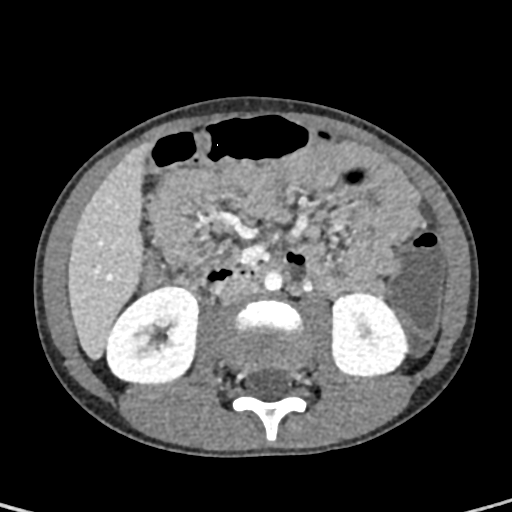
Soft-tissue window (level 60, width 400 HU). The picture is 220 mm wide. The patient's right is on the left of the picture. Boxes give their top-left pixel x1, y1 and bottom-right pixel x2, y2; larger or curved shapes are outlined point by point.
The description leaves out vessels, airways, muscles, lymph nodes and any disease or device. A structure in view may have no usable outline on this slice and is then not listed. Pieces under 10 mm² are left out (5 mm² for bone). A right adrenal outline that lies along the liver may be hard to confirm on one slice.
Pediatric CT, axial slice, male, 6 years old, contrast given.
Outlined structures:
- Liver: outline [145, 143, 149, 146, 143, 161, 141, 184, 139, 276, 111, 323, 101, 353, 92, 359, 78, 337, 69, 298, 69, 265, 74, 236, 84, 210, 101, 184, 126, 155]
- Duodenum: outline [272, 258, 277, 260, 277, 265, 269, 269, 261, 278, 249, 279, 235, 277, 222, 283, 216, 289, 214, 301, 211, 304, 198, 300, 188, 286, 194, 278, 201, 276, 212, 267, 220, 265, 251, 267, 262, 264]
- Small intestine: outline [344, 139, 355, 140, 388, 157, 420, 195, 420, 222, 401, 243, 392, 246, 394, 265, 391, 271, 376, 276, 383, 282, 386, 293, 344, 290, 322, 296, 316, 292, 309, 277, 300, 286, 286, 279, 281, 254, 287, 247, 296, 248, 302, 243, 306, 228, 323, 205, 312, 191, 294, 184, 283, 189, 281, 199, 293, 213, 290, 223, 253, 216, 242, 207, 230, 208, 221, 201, 196, 211, 191, 217, 200, 243, 198, 250, 205, 258, 203, 264, 183, 269, 162, 255, 150, 224, 148, 204, 159, 179, 166, 172, 181, 167, 211, 167, 230, 162, 274, 164, 312, 146, 336, 144]
- Large intestine: x1=139 y1=248 x2=167 y2=294; outline [262, 113, 281, 114, 311, 129, 327, 130, 334, 139, 313, 143, 278, 161, 186, 163, 154, 174, 150, 171, 150, 147, 160, 136, 179, 130, 196, 130, 230, 116]; outline [424, 229, 434, 231, 441, 240, 444, 270, 437, 330, 427, 349, 416, 356, 409, 352, 404, 328, 390, 302, 388, 278, 396, 267, 396, 257, 401, 247]
- Right kidney: outline [168, 286, 187, 290, 197, 303, 195, 348, 190, 364, 180, 375, 163, 382, 120, 379, 110, 370, 105, 353, 115, 323, 139, 298]
- Left kidney: outline [356, 293, 368, 294, 383, 301, 403, 330, 406, 340, 405, 354, 397, 366, 385, 373, 347, 373, 335, 361, 332, 345, 333, 305, 341, 296]
- Bones: outline [239, 397, 252, 397, 262, 402, 268, 403, 277, 402, 287, 397, 298, 397, 302, 399, 306, 404, 303, 411, 292, 410, 287, 412, 277, 424, 275, 439, 269, 440, 266, 436, 266, 428, 262, 420, 254, 411, 250, 409, 240, 411, 234, 409, 233, 402]; x1=238 y1=300 x2=300 y2=330
- Skin surface: outline [236, 97, 320, 104, 378, 126, 405, 143, 434, 168, 451, 189, 469, 224, 477, 253, 479, 287, 476, 319, 467, 352, 449, 383, 427, 406, 400, 425, 363, 443, 313, 454, 255, 457, 208, 457, 159, 449, 114, 431, 87, 412, 61, 384, 44, 353, 34, 311, 34, 263, 46, 219, 68, 181, 98, 150, 138, 124, 189, 104]